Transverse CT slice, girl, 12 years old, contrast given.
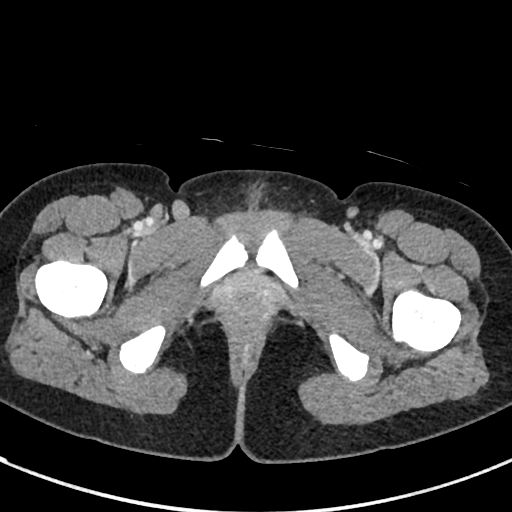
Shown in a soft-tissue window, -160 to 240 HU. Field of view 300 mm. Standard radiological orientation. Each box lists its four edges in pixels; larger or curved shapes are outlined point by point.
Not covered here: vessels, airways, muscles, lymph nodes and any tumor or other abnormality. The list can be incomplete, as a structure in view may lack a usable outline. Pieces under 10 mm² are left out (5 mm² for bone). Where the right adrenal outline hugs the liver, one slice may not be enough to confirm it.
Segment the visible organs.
| Label | Position |
|---|---|
| Right proximal femur | outline (56, 261) (91, 265) (104, 274) (107, 282) (106, 290) (99, 307) (91, 315) (63, 316) (51, 311) (41, 302) (35, 286) (36, 273) (41, 266); 11.3 cm² |
| Left proximal femur | outline (408, 290) (419, 292) (430, 298) (446, 300) (458, 309) (460, 313) (459, 325) (451, 339) (443, 347) (435, 351) (423, 351) (404, 341) (397, 341) (393, 337) (393, 304) (402, 292); 11.2 cm² |
| Other bones | left=119, top=325, right=164, bottom=372; outline (232, 236) (235, 236) (236, 239) (243, 245) (243, 248) (247, 254) (247, 258) (244, 264) (242, 266) (235, 267) (216, 280) (203, 286) (201, 284) (202, 277) (219, 251); outline (272, 230) (276, 231) (277, 236) (285, 249) (293, 271) (296, 275) (298, 282) (295, 287) (286, 283) (273, 270) (268, 267) (259, 265) (256, 261) (256, 256) (258, 254) (260, 246) (266, 236); outline (332, 334) (337, 335) (359, 352) (365, 354) (368, 357) (366, 372) (361, 378) (357, 380) (351, 380) (339, 370) (329, 340) (329, 337) |
| Skin surface | outline (102, 162) (146, 164) (159, 169) (175, 182) (232, 169) (291, 172) (316, 180) (339, 193) (367, 183) (392, 182) (441, 194) (471, 208) (511, 247) (510, 409) (461, 431) (404, 449) (314, 463) (262, 463) (242, 453) (232, 453) (212, 461) (185, 461) (126, 451) (70, 437) (1, 405) (1, 207) (45, 176) (73, 166) |